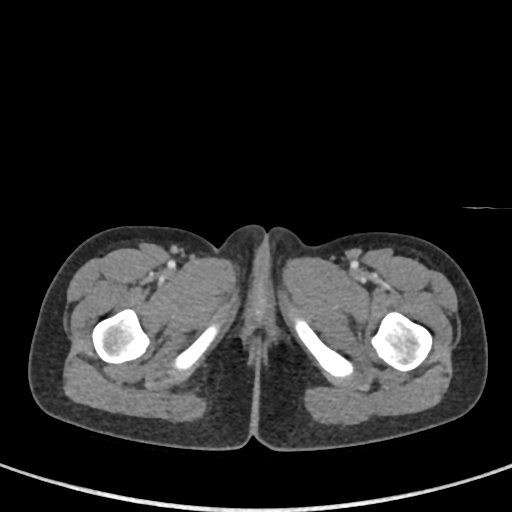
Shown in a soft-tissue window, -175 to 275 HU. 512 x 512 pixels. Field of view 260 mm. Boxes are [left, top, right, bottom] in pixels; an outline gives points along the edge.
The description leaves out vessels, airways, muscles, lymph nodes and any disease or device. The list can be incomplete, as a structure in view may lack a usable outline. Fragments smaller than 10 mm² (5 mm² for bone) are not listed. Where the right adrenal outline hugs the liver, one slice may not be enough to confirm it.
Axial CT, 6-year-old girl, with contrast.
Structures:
Right proximal femur at [93, 310, 149, 362]. Left proximal femur: [371, 313, 431, 370]. Other bones: outline 209,328 212,328 215,331 213,338 209,344 197,359 188,367 178,367 176,364 177,358; outline 301,321 304,322 311,329 324,345 350,364 351,370 348,374 344,376 334,375 327,371 320,364 316,357 304,343 297,331 296,326. Skin surface: outline 250,225 283,228 313,243 364,232 393,232 421,238 443,250 465,274 483,316 487,375 474,405 453,421 412,435 355,447 297,452 279,452 259,445 228,451 149,445 70,425 52,417 38,405 28,380 28,358 36,320 54,276 81,243 102,231 121,226 171,227 209,240 220,240.